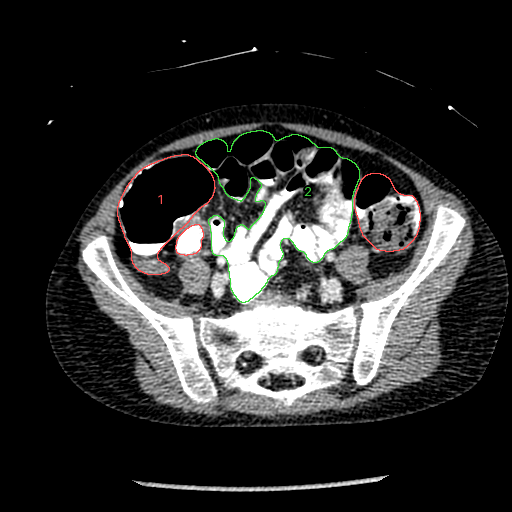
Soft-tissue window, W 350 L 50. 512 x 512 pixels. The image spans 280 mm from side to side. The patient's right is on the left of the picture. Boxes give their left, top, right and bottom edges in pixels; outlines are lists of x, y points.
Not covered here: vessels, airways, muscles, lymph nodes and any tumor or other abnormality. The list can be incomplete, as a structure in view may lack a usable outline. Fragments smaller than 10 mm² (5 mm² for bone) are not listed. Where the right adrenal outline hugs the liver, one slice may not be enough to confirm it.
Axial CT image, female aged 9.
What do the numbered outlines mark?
1: large intestine
2: small intestine
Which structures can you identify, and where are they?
[{"structure": "large intestine", "location": ["outline (181, 154) (193, 156) (209, 170) (214, 180) (214, 192) (158, 252) (158, 259) (169, 270) (161, 274) (147, 274) (132, 263) (131, 251) (117, 216) (118, 202) (139, 170) (158, 160)", "left=175, top=224, right=203, bottom=255", "outline (370, 173) (385, 175) (399, 193) (412, 195) (417, 201) (420, 212) (419, 228) (414, 239) (403, 249) (393, 251) (376, 249) (362, 235) (354, 208) (354, 197) (361, 179)"]},
{"structure": "small intestine", "location": ["outline (256, 130) (269, 132) (276, 140) (298, 134) (318, 147) (331, 147) (341, 157) (356, 164) (359, 179) (352, 196) (352, 214) (346, 237) (317, 262) (310, 261) (288, 238) (284, 238) (280, 243) (283, 255) (276, 273) (252, 298) (241, 302) (230, 288) (226, 259) (212, 253) (208, 219) (218, 215) (224, 220) (223, 235) (227, 241) (240, 224) (248, 229) (264, 209) (262, 200) (255, 201) (261, 184) (252, 177) (245, 197) (241, 201) (234, 199) (225, 193) (217, 175) (196, 156) (195, 151) (200, 144) (214, 138) (223, 140) (229, 151) (239, 135)"]},
{"structure": "skeleton", "location": ["outline (102, 236) (105, 237) (120, 275) (140, 301) (163, 316) (191, 319) (197, 354) (213, 390) (209, 400) (199, 403) (184, 390) (168, 348) (157, 330) (140, 311) (105, 284) (84, 260) (83, 251)", "outline (262, 304) (278, 308) (297, 306) (317, 314) (351, 307) (355, 318) (353, 354) (348, 358) (345, 373) (334, 383) (306, 392) (290, 404) (285, 403) (285, 397) (275, 398) (228, 385) (226, 379) (219, 375) (200, 338) (200, 318) (226, 319) with a hole (310, 344) (319, 344) (331, 353) (320, 366) (306, 364) (295, 356) with a hole (247, 349) (268, 358) (268, 365) (248, 378) (234, 371) (232, 365) (237, 355) with a hole (268, 372) (286, 376) (300, 374) (306, 382) (294, 390) (272, 392) (256, 383) (259, 376)", "outline (440, 206) (456, 212) (464, 220) (464, 224) (445, 256) (414, 288) (406, 303) (397, 312) (375, 374) (369, 381) (360, 384) (355, 379) (353, 371) (364, 316) (361, 305) (393, 293) (413, 273) (427, 249)"]},
{"structure": "outer skin contour", "location": ["outline (255, 103) (316, 106) (352, 118) (401, 144) (435, 168) (468, 198) (482, 216) (510, 271) (510, 298) (485, 368) (467, 391) (435, 407) (371, 423) (206, 429) (155, 423) (116, 411) (83, 392) (63, 371) (48, 336) (46, 291) (54, 264) (93, 196) (131, 154) (165, 130) (205, 112)"]}]